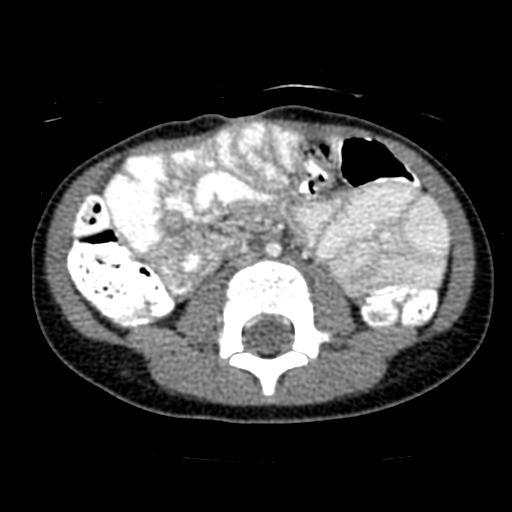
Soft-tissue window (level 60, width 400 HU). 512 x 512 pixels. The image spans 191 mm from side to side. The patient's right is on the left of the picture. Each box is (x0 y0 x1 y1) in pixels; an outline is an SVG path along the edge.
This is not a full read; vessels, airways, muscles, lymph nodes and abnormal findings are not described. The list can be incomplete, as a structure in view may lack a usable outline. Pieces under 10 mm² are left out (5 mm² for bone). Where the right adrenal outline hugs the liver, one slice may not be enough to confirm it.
Transverse CT slice, 2-year-old male, with intravenous and oral contrast.
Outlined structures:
| Structure | Location |
|---|---|
| Large intestine | outline M91 193L103 198L120 237L153 270L171 295L175 306L165 317L137 329H128L92 307L72 281L67 267L72 227L84 198Z; outline M342 135H370L383 140L416 174L421 188L416 189L398 180H386L356 188L337 189L317 199L301 196L297 191L298 176L291 158L293 146L306 139Z; outline M400 283L421 284L437 290V307L430 320L423 326L397 323L384 327L367 326L360 317V310L369 290L376 286Z; 23.5 cm² |
| Small intestine | outline M248 120L270 121L305 136L289 148V160L297 179L295 191L305 200L317 201L340 190H356L389 181L429 193L449 230L448 264L439 287L413 281L379 283L369 287L360 304L356 305L322 265L299 248L284 231L276 243H263L247 250L204 280L188 298L178 302L153 266L135 252L120 232L103 194L104 187L129 154L190 146L213 136L224 126Z; 50.5 cm² |
| Bones | outline M266 261L290 266L299 272L312 305L313 326L328 335L327 340L319 343L314 358L308 357L304 365L289 368L277 377L270 395L263 392L260 379L255 374L231 365L229 357H221L219 342L230 281L242 269Z with a hole M262 311L281 314L294 324L293 349L274 359H262L242 352V326Z |
| Skin surface | outline M286 104L348 114L401 136L435 157L461 184L483 224L493 262L491 317L485 336L472 357L441 384L393 407L350 418L290 424H241L161 415L126 403L72 371L46 341L36 318L31 290L34 233L48 200L62 180L94 154L150 126L200 114H246Z |